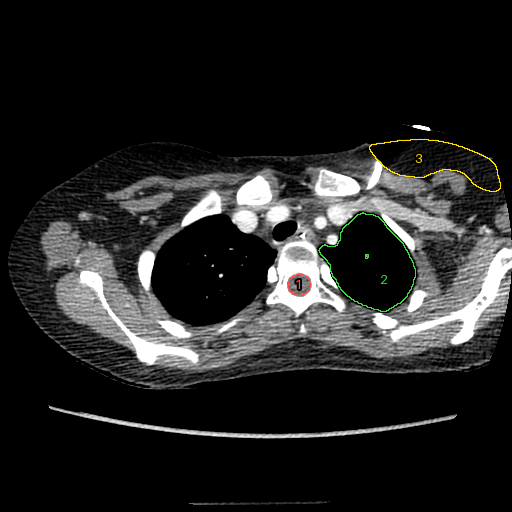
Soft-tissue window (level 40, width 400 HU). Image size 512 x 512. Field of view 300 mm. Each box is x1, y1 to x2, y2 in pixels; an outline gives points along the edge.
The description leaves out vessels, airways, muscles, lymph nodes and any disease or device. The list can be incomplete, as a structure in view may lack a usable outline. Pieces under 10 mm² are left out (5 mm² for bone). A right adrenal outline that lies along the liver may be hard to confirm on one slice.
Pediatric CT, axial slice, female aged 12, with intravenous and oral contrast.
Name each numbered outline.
1: spinal canal
2: left lung
3: left breast
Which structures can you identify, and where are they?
| Label | Position |
|---|---|
| Right breast | outline [148, 142, 190, 146, 211, 152, 219, 159, 213, 168, 188, 177, 152, 174, 109, 192, 95, 191, 86, 185, 83, 177, 85, 170, 112, 154] |
| Right lung | outline [209, 216, 226, 217, 243, 234, 263, 241, 275, 256, 267, 268, 263, 286, 248, 303, 226, 319, 197, 325, 176, 317, 167, 309, 154, 290, 152, 271, 160, 251, 170, 240]; x1=274 y1=222 x2=291 y2=239 |
| Spinal canal | outline [296, 274, 303, 274, 307, 276, 310, 282, 309, 290, 302, 295, 293, 294, 288, 289, 289, 279] |
| Esophagus | x1=295 y1=227 x2=313 y2=241 |
| Left lung | outline [362, 212, 378, 216, 384, 222, 403, 243, 415, 268, 415, 277, 407, 296, 386, 311, 367, 307, 347, 296, 318, 250, 324, 244, 336, 245, 342, 228] |
| Left breast | outline [410, 139, 448, 142, 489, 158, 496, 166, 500, 188, 496, 191, 482, 189, 473, 184, 463, 173, 449, 169, 424, 177, 399, 175, 384, 167, 369, 149, 371, 144] |
| Skeleton | outline [83, 271, 94, 272, 100, 277, 103, 296, 109, 309, 129, 331, 148, 342, 190, 350, 197, 356, 197, 359, 193, 361, 182, 355, 173, 353, 160, 354, 150, 363, 140, 359, 131, 340, 104, 307, 97, 292, 93, 288, 81, 282, 80, 274]; outline [147, 252, 152, 254, 153, 264, 149, 276, 149, 282, 146, 287, 142, 284, 140, 280, 138, 273, 138, 265, 141, 256]; x1=162 y1=321 x2=188 y2=337; outline [212, 192, 215, 192, 220, 198, 220, 210, 217, 212, 208, 213, 189, 223, 183, 223, 184, 218]; outline [257, 176, 260, 176, 267, 183, 271, 198, 267, 202, 259, 205, 248, 205, 240, 203, 238, 201, 238, 191, 244, 184]; outline [282, 255, 293, 262, 312, 262, 318, 267, 325, 265, 334, 283, 332, 285, 323, 280, 322, 283, 342, 301, 343, 308, 338, 310, 329, 303, 318, 301, 297, 312, 281, 302, 269, 303, 267, 300, 268, 297, 275, 289, 276, 283, 269, 279, 268, 272, 271, 268, 278, 266, 279, 259] with a hole [298, 272, 307, 275, 311, 280, 311, 288, 303, 296, 292, 295, 286, 286, 288, 278]; x1=285 y1=242 x2=315 y2=252; outline [321, 170, 333, 172, 351, 178, 357, 183, 359, 187, 358, 190, 348, 195, 320, 195, 316, 191, 316, 185, 318, 181, 318, 173]; x1=375 y1=314 x2=395 y2=328; outline [385, 215, 412, 239, 412, 248, 409, 247, 388, 225, 383, 217]; outline [504, 248, 510, 250, 510, 258, 503, 261, 505, 263, 510, 260, 510, 268, 500, 280, 496, 296, 478, 316, 472, 334, 467, 340, 458, 343, 454, 343, 452, 340, 462, 328, 463, 321, 460, 318, 438, 323, 397, 339, 392, 338, 391, 334, 395, 329, 437, 320, 461, 310, 469, 304, 481, 291, 490, 263, 497, 253]; x1=408 y1=290 x2=424 y2=311 |
| Outer skin contour | outline [416, 136, 453, 142, 480, 152, 493, 161, 510, 210, 510, 302, 491, 354, 474, 369, 456, 373, 368, 373, 304, 368, 210, 381, 179, 389, 137, 387, 81, 363, 53, 341, 28, 314, 10, 279, 10, 245, 32, 207, 49, 190, 117, 150, 147, 142, 176, 142, 233, 157, 279, 157, 338, 152, 363, 144] |